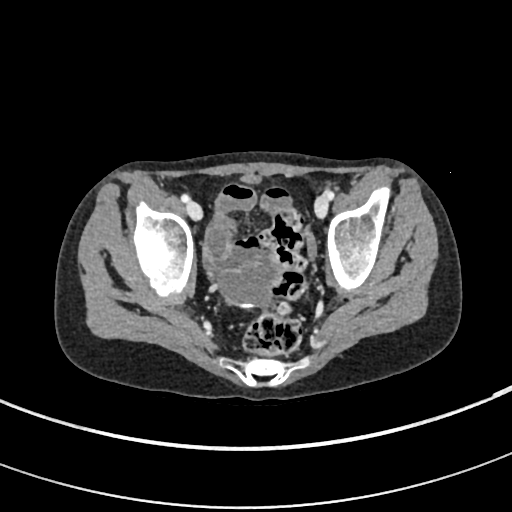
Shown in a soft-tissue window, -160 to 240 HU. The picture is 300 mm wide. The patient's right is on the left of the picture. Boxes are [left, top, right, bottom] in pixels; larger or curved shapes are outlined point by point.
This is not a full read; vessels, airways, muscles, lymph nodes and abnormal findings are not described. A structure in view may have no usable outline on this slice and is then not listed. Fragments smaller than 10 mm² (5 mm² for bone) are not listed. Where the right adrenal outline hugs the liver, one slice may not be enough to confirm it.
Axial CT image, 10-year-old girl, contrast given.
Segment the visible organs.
- Small intestine: outline 229,182 248,186 258,195 267,187 282,186 289,191 293,201 292,207 270,215 259,206 251,211 228,214 239,222 237,238 254,234 274,255 277,279 269,287 270,298 258,308 230,304 218,285 208,279 202,263 204,233 214,213 214,199; [304, 224, 316, 261]
- Rectum: outline 272,299 286,301 291,306 292,312 289,317 301,322 303,334 300,343 294,350 278,355 260,356 244,350 242,338 251,321 262,313 263,306
- Large intestine: outline 291,209 299,211 305,221 302,229 304,244 300,252 307,260 303,269 307,286 303,294 295,300 275,297 270,293 272,285 278,280 279,267 274,253 258,237 260,232 272,225 274,214
- Bones: outline 141,202 154,211 175,214 185,222 190,231 193,245 192,262 185,285 179,292 174,290 166,296 160,295 142,270 134,242 136,208; outline 260,359 274,360 284,364 284,375 291,368 295,366 300,366 303,363 302,361 305,359 307,360 307,364 303,367 297,367 293,369 282,382 274,385 271,385 270,382 277,375 276,373 261,375 252,373 251,377 255,381 255,384 248,385 232,369 227,367 232,367 245,377 246,365 253,360; outline 383,187 389,190 389,195 373,265 358,286 347,289 336,279 329,259 327,242 331,221 342,212 362,206 375,190
- Skin surface: outline 248,150 296,152 343,161 390,158 417,174 439,199 451,225 459,255 461,315 445,347 418,367 386,379 281,401 199,399 169,392 145,391 105,381 79,369 62,350 56,334 54,282 64,234 82,199 105,176 130,162 179,161